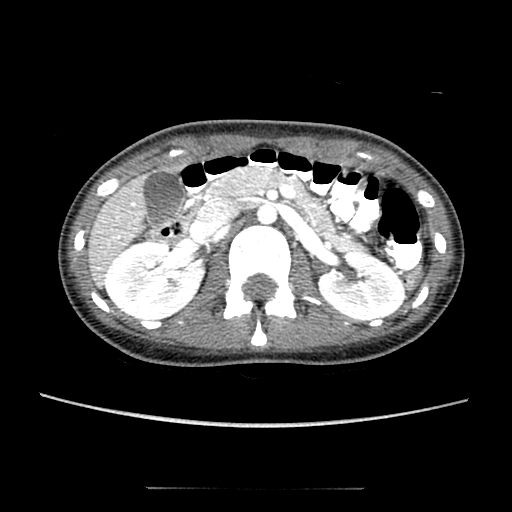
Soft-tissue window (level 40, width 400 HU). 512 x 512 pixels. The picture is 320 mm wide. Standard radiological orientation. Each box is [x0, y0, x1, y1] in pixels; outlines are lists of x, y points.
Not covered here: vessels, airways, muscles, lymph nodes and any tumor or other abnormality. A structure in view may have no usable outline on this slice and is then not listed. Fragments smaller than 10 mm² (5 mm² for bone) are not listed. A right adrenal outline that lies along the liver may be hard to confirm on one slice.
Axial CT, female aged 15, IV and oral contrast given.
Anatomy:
- Liver: outline 150,171 143,177 141,186 141,203 144,210 143,225 110,260 99,287 92,277 87,258 88,242 98,212 102,205 119,189; [159, 162, 185, 170]
- Right kidney: outline 141,242 169,246 168,251 157,262 157,267 168,279 175,278 198,258 205,267 193,297 178,311 159,319 140,319 124,312 112,301 104,285 106,273 116,257 128,246
- Gallbladder: [142, 171, 183, 227]
- Duodenum: outline 196,202 199,202 199,205 189,222 188,232 176,244 172,245 163,241 146,239 146,234 148,230 155,231 169,226 177,218 183,209
- Large intestine: outline 259,146 282,148 327,162 362,168 404,186 417,202 422,217 425,275 418,287 409,292 403,275 372,240 336,217 328,201 310,189 306,180 294,173 286,174 279,167 251,163 236,165 211,179 197,197 186,204 187,190 181,170 190,162 213,155 246,153
- Pancreas: outline 245,166 278,169 286,177 295,176 298,178 314,200 327,206 335,230 343,237 367,247 369,251 352,249 341,252 336,250 334,244 322,237 304,215 296,203 298,194 288,183 263,189 254,194 211,195 206,193 209,186 218,177
- Spinal canal: [242, 273, 276, 299]
- Left kidney: outline 350,252 363,252 377,258 401,279 405,287 405,298 396,311 384,317 360,320 341,312 322,295 318,281 323,274 332,269 350,280 357,281 360,278 346,260 346,255
- Bones: [74, 231, 83, 249]; [92, 294, 108, 310]; [98, 179, 117, 195]; [142, 320, 159, 328]; [171, 150, 180, 155]; outline 251,226 275,228 285,241 290,259 287,282 293,296 295,311 293,317 266,312 266,304 275,296 278,284 263,272 250,275 241,286 243,297 251,303 250,310 239,316 230,318 224,316 230,278 231,247 240,233; [252, 324, 265, 345]; [307, 297, 317, 303]; [371, 320, 380, 325]; [413, 288, 427, 306]; [418, 191, 433, 206]; [434, 234, 445, 252]
- Skin surface: outline 221,119 292,120 348,126 377,134 412,156 448,196 463,237 464,257 459,283 437,319 416,339 387,355 361,363 331,366 292,363 246,363 219,367 158,365 134,359 97,335 72,307 58,265 60,233 74,198 104,163 134,142 177,124